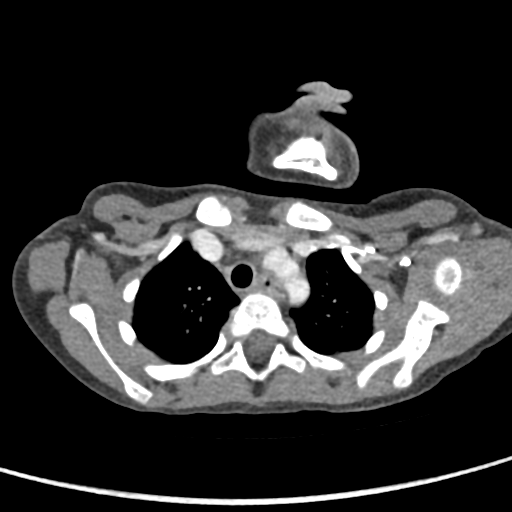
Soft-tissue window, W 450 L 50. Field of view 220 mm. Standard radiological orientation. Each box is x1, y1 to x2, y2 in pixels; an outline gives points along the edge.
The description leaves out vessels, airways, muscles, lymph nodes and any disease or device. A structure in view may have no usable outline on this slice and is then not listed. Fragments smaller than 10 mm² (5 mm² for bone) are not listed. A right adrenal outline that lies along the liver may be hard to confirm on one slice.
Axial CT, 3 y, male, with contrast.
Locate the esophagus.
At x1=256 y1=271 x2=286 y2=301.
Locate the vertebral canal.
At x1=247 y1=331 x2=271 y2=361.
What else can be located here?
- Right lung: outline [183, 244, 187, 244, 196, 256, 219, 273, 237, 300, 219, 324, 217, 338, 211, 348, 190, 361, 169, 359, 149, 347, 134, 328, 136, 299, 142, 283]
- Left lung: outline [321, 250, 334, 250, 371, 295, 373, 310, 369, 335, 357, 347, 317, 351, 302, 340, 298, 331, 298, 313, 308, 305, 312, 297, 306, 265, 308, 259]
- Bone: outline [78, 304, 87, 304, 91, 308, 94, 315, 96, 331, 100, 343, 114, 364, 130, 379, 151, 393, 151, 395, 146, 401, 136, 399, 127, 393, 122, 379, 100, 351, 88, 330, 83, 324, 70, 314, 70, 308]; x1=119 y1=321 x2=135 y2=345; x1=123 y1=279 x2=139 y2=302; outline [220, 334, 223, 334, 226, 341, 223, 349, 209, 361, 198, 365, 194, 369, 194, 371, 188, 376, 182, 378, 160, 380, 151, 376, 145, 369, 149, 365, 187, 365, 196, 362, 203, 358, 214, 348, 218, 342]; x1=158 y1=234 x2=181 y2=259; x1=196 y1=197 x2=231 y2=226; outline [237, 341, 241, 344, 243, 355, 248, 366, 258, 375, 268, 368, 271, 356, 278, 344, 283, 346, 284, 350, 289, 356, 297, 357, 303, 360, 305, 363, 304, 368, 299, 372, 283, 363, 280, 363, 269, 371, 262, 379, 251, 378, 244, 372, 236, 369, 228, 369, 218, 374, 213, 373, 211, 369, 212, 365, 228, 353]; x1=231 y1=293 x2=288 y2=336; outline [301, 138, 313, 138, 321, 143, 325, 150, 326, 161, 336, 171, 336, 176, 334, 179, 330, 180, 317, 173, 297, 168, 278, 168, 273, 164, 274, 160, 278, 156, 284, 153, 294, 142]; x1=286 y1=202 x2=331 y2=230; outline [294, 336, 296, 336, 308, 349, 316, 354, 333, 358, 341, 362, 343, 366, 340, 369, 333, 370, 325, 369, 322, 367, 314, 367, 303, 355, 295, 349, 292, 342]; x1=342 y1=248 x2=361 y2=273; outline [421, 300, 443, 311, 448, 316, 448, 320, 437, 323, 433, 327, 429, 345, 411, 368, 411, 381, 405, 386, 396, 386, 394, 384, 394, 378, 404, 363, 404, 359, 399, 358, 381, 365, 365, 384, 360, 387, 357, 381, 358, 375, 371, 362, 384, 356, 401, 343, 405, 336, 408, 321]; x1=366 y1=330 x2=384 y2=353; x1=374 y1=291 x2=387 y2=309; x1=433 y1=259 x2=461 y2=293
- Body surface (skin): outline [317, 85, 330, 86, 341, 96, 340, 119, 358, 158, 357, 174, 351, 189, 354, 196, 368, 198, 405, 188, 431, 188, 453, 194, 488, 216, 510, 224, 510, 337, 485, 350, 422, 394, 370, 411, 160, 414, 119, 405, 79, 381, 40, 342, 16, 303, 14, 267, 26, 245, 45, 228, 73, 211, 95, 189, 111, 182, 162, 186, 204, 183, 251, 185, 254, 178, 248, 162, 248, 143, 253, 126, 263, 115, 288, 104]